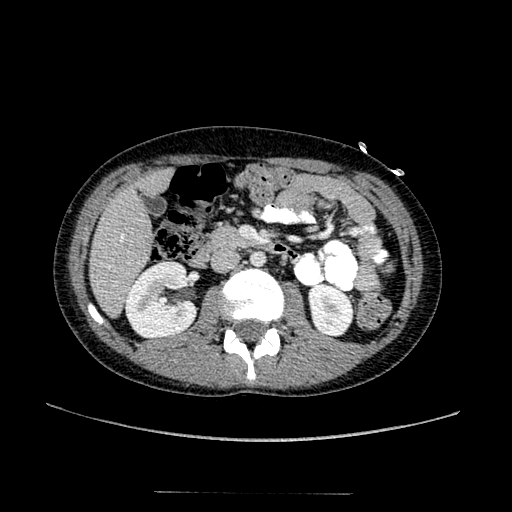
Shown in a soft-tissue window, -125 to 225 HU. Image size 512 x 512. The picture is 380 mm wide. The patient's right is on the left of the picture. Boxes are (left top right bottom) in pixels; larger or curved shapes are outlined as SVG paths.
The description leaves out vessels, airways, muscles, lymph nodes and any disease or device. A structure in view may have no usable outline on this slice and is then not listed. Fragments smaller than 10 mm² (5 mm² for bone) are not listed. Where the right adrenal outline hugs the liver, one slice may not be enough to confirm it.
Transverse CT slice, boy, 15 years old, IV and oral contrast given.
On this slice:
Liver at outline M165 167L175 170L164 191L158 194L137 191L150 219L151 246L147 259L127 290L119 314L111 317L99 305L90 280V252L96 226L105 206L126 184L148 171Z. The gallbladder is at (140 193 167 215). Pancreas at (209 226 244 244). The duodenum is at outline M243 243H260L265 245L280 243L298 253L299 258L294 263L290 260V258L287 255L282 253H271L264 248L219 247L211 253L208 260L205 263L207 267L200 268L191 265V262L194 258L206 246H221L226 244Z. Small intestine at outline M300 172L343 180L374 207L379 235L395 267L392 276L380 289L344 291L322 279L302 284L294 274V266L304 254L315 252L331 240L342 239L355 248L357 246L354 239L341 232L353 222L340 203L334 211H318L315 224H269L252 215V206L264 208L273 204L281 191L295 183Z. The large intestine is at outline M201 163H221L228 176L226 189L204 217L202 244L188 261L164 258L148 263L155 230L177 199L170 190L176 171L183 165Z; (234 163 294 204); (356 292 393 330). Right kidney at outline M163 261L181 264L186 270V275L175 287H167L159 292L157 301L167 307L187 301L195 306L196 314L193 321L178 333L157 338L144 337L131 327L126 317L125 303L137 277L150 266Z. Left kidney: (308 284 353 335). Skeleton: (89 306 102 322); (223 269 283 321); outline M228 330H231L235 334L238 340L245 345L249 352L250 358L253 363V370L255 375L253 378L248 377V366L245 360L235 353L228 352L224 348V337Z; (253 328 279 357). The outer skin contour is at outline M206 126L271 128L360 146L401 175L435 233L441 259V288L427 328L396 365L355 387L310 397L253 394L187 397L163 393L121 377L97 361L78 340L60 309L54 286L56 241L74 196L102 164L127 148L172 132Z.